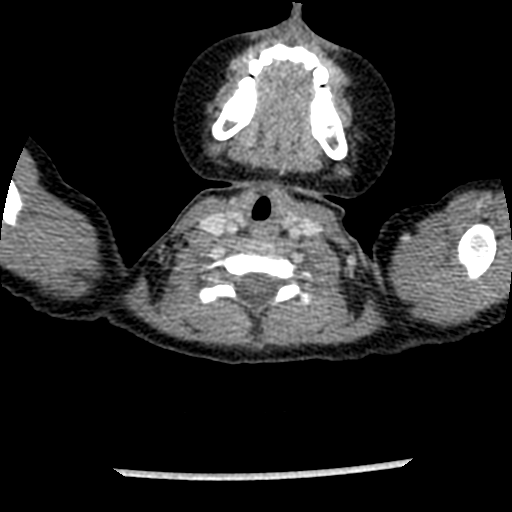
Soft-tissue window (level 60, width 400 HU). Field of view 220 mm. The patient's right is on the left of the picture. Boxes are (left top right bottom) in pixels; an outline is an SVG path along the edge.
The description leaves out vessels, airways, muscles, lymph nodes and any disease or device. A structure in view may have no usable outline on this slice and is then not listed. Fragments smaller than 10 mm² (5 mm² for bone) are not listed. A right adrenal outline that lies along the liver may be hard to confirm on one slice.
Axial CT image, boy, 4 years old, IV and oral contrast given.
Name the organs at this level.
Spinal canal and esophagus.
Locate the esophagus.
At (250 221 280 239).
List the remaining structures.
Spinal canal: (236 272 282 302)
Skeleton: (3 183 22 225); (199 284 235 303); outline M242 253H250L259 256H271L276 259L282 258L287 260L294 267L292 270V275L287 278H281L265 272L257 271H249L238 275L229 272L223 264L209 267L215 262L221 260L222 261L230 256Z; outline M277 43L291 48L302 46L315 54L329 71L331 69L328 81L319 86L329 87L333 105L341 121L347 146L346 154L342 158L330 157L311 133L309 115L310 103L314 97L315 68L307 70L301 62L294 63L288 59L277 63L274 59L258 74L257 103L250 122L227 139L219 140L213 135L212 126L224 104L237 89L238 82L246 76L256 78L248 71V63L244 60H249L250 54L258 59L263 49Z; (275 283 308 303); (458 224 496 278)
Outer skin contour: outline M292 17L368 60L385 80L393 99L395 138L389 161L374 184L347 207V223L358 237H371L392 214L403 208L433 200L471 181L492 182L503 193L510 206V304L495 324L454 342L354 360L232 364L163 349L105 323L52 317L1 286V203L26 151L32 148L41 150L70 184L98 205L126 253L142 251L171 224L199 187L196 175L180 151L173 127L175 98L186 70L203 50L218 40Z